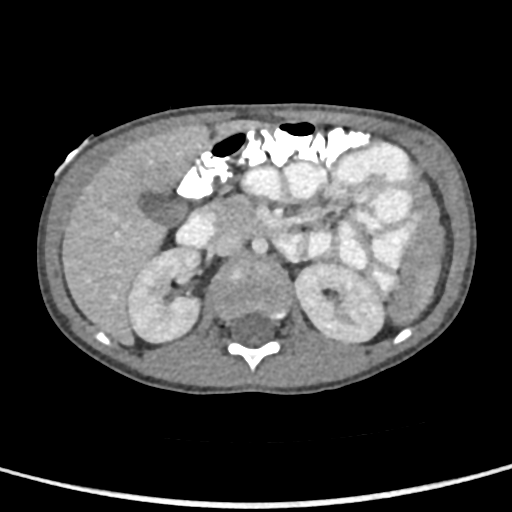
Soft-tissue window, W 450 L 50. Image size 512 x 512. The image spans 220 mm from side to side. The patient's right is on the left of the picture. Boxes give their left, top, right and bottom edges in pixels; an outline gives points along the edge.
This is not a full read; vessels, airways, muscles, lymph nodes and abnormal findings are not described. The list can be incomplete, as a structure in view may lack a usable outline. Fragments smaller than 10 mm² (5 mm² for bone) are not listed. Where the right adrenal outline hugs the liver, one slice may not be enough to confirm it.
CT, axial slice, 2 y, male, with contrast.
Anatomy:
- Liver: outline (231, 120) (271, 125) (222, 136) (197, 155) (171, 191) (144, 190) (135, 201) (142, 214) (163, 227) (166, 233) (156, 251) (131, 280) (126, 314) (134, 342) (126, 345) (92, 321) (70, 290) (62, 261) (70, 213) (98, 170) (120, 149) (178, 128)
- Right kidney: outline (175, 248) (197, 251) (200, 264) (185, 285) (178, 284) (173, 276) (169, 280) (169, 290) (161, 297) (161, 301) (167, 306) (178, 297) (193, 297) (199, 300) (200, 308) (195, 321) (185, 333) (170, 341) (153, 343) (141, 337) (133, 328) (128, 300) (141, 270) (160, 253)
- Gallbladder: left=137, top=192, right=187, bottom=227
- Duodenum: left=175, top=209, right=215, bottom=250; left=270, top=232, right=304, bottom=263
- Large intestine: outline (285, 120) (311, 121) (320, 126) (365, 132) (380, 140) (375, 145) (345, 153) (334, 169) (307, 160) (290, 160) (281, 167) (268, 162) (252, 165) (238, 174) (230, 191) (212, 195) (195, 205) (176, 191) (199, 155) (225, 136) (271, 128); outline (411, 162) (415, 162) (421, 169) (439, 205) (440, 223) (445, 230) (446, 249) (440, 261) (421, 267) (413, 296) (412, 320) (409, 324) (400, 326) (392, 321) (388, 304) (401, 285) (400, 265) (424, 217) (423, 209) (413, 208) (414, 194) (409, 171)
- Pancreas: outline (233, 194) (243, 194) (248, 197) (256, 221) (269, 230) (269, 235) (267, 237) (260, 233) (244, 242) (223, 239) (212, 243) (216, 232) (216, 213) (214, 211) (202, 212) (200, 207) (215, 198) (222, 198)
- Spinal canal: left=232, top=314, right=272, bottom=347
- Small intestine: outline (384, 141) (396, 144) (409, 156) (407, 173) (411, 209) (422, 211) (396, 270) (399, 284) (386, 301) (373, 284) (354, 269) (333, 261) (312, 261) (305, 254) (303, 232) (330, 228) (350, 212) (355, 204) (353, 199) (312, 196) (304, 201) (277, 201) (260, 195) (250, 196) (239, 185) (242, 174) (259, 165) (281, 169) (290, 162) (306, 161) (333, 171) (348, 154) (372, 148)
- Left kidney: outline (317, 264) (336, 265) (351, 270) (374, 288) (381, 300) (384, 318) (379, 330) (371, 338) (347, 341) (331, 337) (322, 332) (308, 316) (300, 303) (295, 284) (305, 268)
- Spleen: outline (436, 263) (440, 265) (440, 269) (438, 278) (433, 286) (433, 294) (419, 314) (416, 317) (414, 317) (415, 294) (422, 273) (422, 269) (426, 266) (430, 266)
- Bones: outline (269, 342) (276, 342) (279, 345) (279, 349) (274, 353) (265, 355) (255, 365) (253, 369) (250, 367) (242, 355) (232, 354) (228, 350) (228, 346) (231, 343) (237, 343) (250, 349) (257, 349); left=394, top=329, right=410, bottom=342
- Skin surface: outline (273, 103) (333, 104) (382, 110) (425, 125) (446, 143) (465, 176) (476, 225) (473, 272) (464, 301) (453, 320) (429, 344) (396, 365) (342, 387) (305, 394) (192, 394) (171, 391) (122, 375) (80, 349) (51, 317) (40, 290) (37, 270) (40, 216) (52, 180) (63, 161) (88, 138) (157, 112) (198, 105)